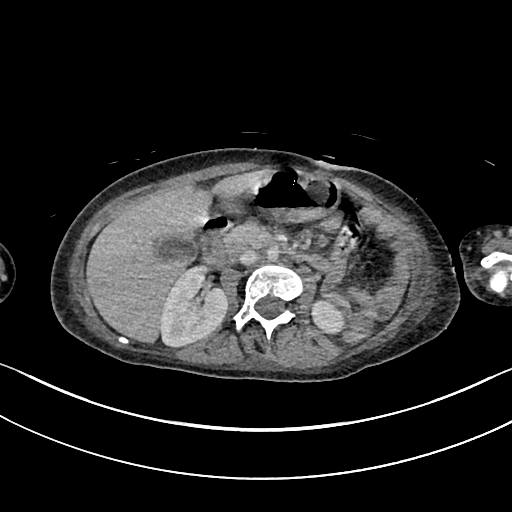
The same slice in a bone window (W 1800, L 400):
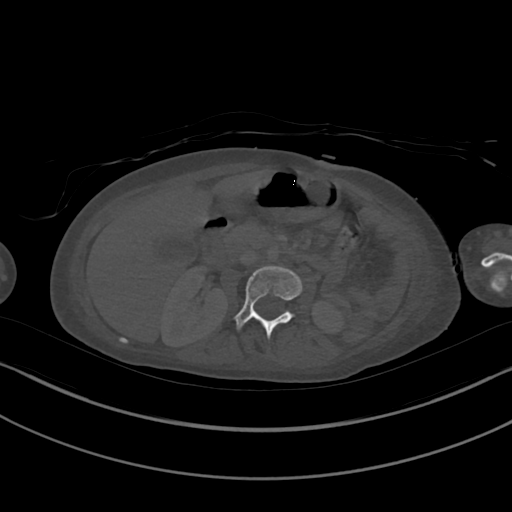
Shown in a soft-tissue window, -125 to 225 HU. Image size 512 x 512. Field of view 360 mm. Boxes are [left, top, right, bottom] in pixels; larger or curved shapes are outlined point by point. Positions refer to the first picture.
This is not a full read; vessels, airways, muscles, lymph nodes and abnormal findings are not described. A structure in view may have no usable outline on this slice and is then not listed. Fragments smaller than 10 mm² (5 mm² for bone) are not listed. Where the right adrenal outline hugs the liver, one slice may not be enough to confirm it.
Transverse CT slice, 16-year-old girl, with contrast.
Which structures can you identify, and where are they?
The liver is at outline 259,170 271,170 272,174 267,181 238,197 215,195 210,200 195,235 163,231 151,238 149,253 158,267 184,268 171,284 161,306 157,339 154,342 143,341 112,327 98,311 86,278 90,252 103,230 123,212 150,198 184,187 209,188 222,178. The gallbladder is at [151, 233, 198, 267]. Right kidney at outline 195,266 204,266 206,273 191,299 193,304 196,307 202,306 210,290 219,288 227,299 227,310 221,322 212,332 185,345 169,346 163,342 161,336 161,317 164,304 176,281 187,270. The duodenum is at [199, 215, 239, 269]; outline 281,245 287,246 292,250 314,254 325,258 330,264 330,270 324,274 307,262 297,261 291,257 282,254 279,250 279,247. Stomach at outline 279,169 298,170 334,181 340,189 340,202 337,208 321,218 297,224 280,223 256,215 235,217 219,208 219,197 239,198 268,183. Pancreas at [225, 218, 273, 250]. Left kidney: [311, 300, 345, 334]. Large intestine at [317, 211, 342, 233]; [342, 329, 371, 344]. The small intestine is at outline 346,194 375,210 400,232 410,262 408,282 395,313 388,320 377,321 372,328 361,330 351,327 344,313 321,295 324,280 333,267 334,243 345,219 340,204 with a hole 368,225 374,226 376,235 387,240 394,249 392,274 374,296 362,287 343,292 337,287 337,282 345,274 349,253. Bones: outline 264,266 287,268 298,276 301,281 301,291 289,300 283,299 278,295 270,296 266,294 258,298 254,303 254,310 267,320 272,320 287,310 293,314 287,322 276,325 269,338 259,320 252,317 238,328 234,318 244,304 248,279 256,270; outline 494,252 509,254 510,260 501,259 489,267 484,267 481,264 481,261 485,257; [490, 272, 506, 291]. Skin surface at outline 220,148 292,152 328,164 371,172 403,190 432,220 453,259 451,265 461,299 447,326 431,340 391,361 342,379 307,383 223,379 133,365 75,338 54,312 50,280 60,243 76,216 98,193 138,168 182,154; outline 491,224 511,226 510,306 493,305 477,298 471,293 462,277 463,269 460,265 459,252 461,241 473,230.